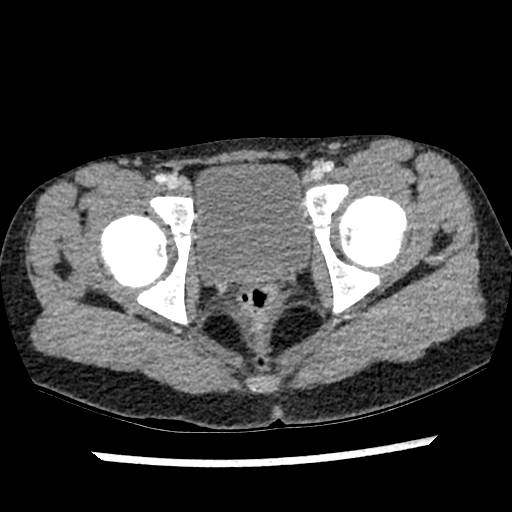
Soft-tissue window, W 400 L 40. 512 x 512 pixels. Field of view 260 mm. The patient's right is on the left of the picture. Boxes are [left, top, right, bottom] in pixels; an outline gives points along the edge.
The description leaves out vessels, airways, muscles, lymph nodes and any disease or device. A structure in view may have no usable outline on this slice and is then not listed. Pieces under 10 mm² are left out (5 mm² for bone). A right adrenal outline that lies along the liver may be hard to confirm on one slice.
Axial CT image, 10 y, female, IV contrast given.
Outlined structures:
Right femoral head: outline 124,216 150,220 165,238 166,264 154,280 144,285 132,286 120,282 111,273 102,256 101,241 105,228; 9.6 cm². The urinary bladder is at outline 248,164 286,164 296,173 309,236 309,257 303,265 284,271 252,271 224,277 206,275 198,259 196,179 212,167; 29.7 cm². The rectum is at outline 250,283 275,283 279,286 281,291 280,306 269,327 266,348 263,352 260,352 256,347 248,318 235,297 237,290 241,286; 5.1 cm². Uterus and cervix at [236, 273, 295, 284]; 1.4 cm². Left femoral head at outline 369,196 391,200 400,206 405,214 406,223 399,252 393,260 384,264 374,265 357,261 346,253 341,242 340,224 345,213 352,204; 9.5 cm². Other bones: outline 166,196 178,196 192,200 194,218 189,230 190,248 183,296 186,323 167,318 137,300 142,292 159,281 163,281 172,272 178,260 178,249 171,226 150,204 153,198; outline 331,184 344,184 348,192 330,215 328,224 330,247 341,262 374,273 379,277 379,283 376,286 338,312 333,310 333,289 329,270 315,235 316,227 305,204 306,193 310,189. Skin surface at outline 365,134 406,138 441,148 455,156 474,175 510,238 510,300 491,353 475,373 431,395 367,417 308,427 277,425 245,432 218,432 184,423 115,415 46,389 32,377 1,300 0,249 1,237 14,214 37,187 77,166 117,154 235,138 317,138.